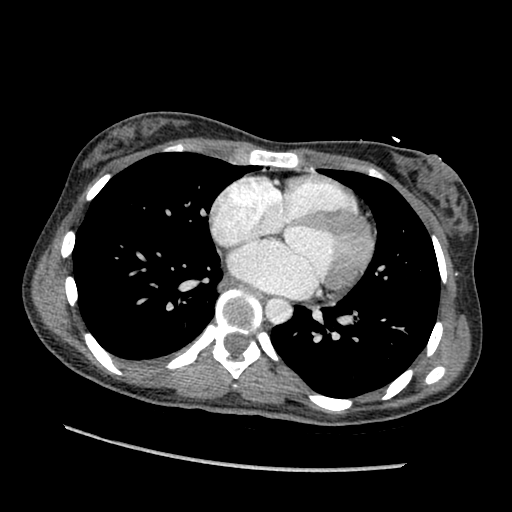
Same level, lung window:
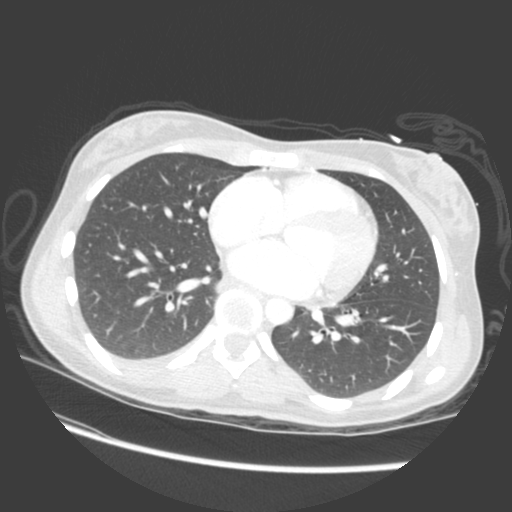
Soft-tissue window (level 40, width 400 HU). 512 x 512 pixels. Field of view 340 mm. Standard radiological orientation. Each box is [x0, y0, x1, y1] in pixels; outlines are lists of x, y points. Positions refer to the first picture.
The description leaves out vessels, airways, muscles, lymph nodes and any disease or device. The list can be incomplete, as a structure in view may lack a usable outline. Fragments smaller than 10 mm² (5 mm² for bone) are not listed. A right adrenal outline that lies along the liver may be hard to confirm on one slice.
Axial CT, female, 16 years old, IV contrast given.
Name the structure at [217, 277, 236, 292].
Esophagus.
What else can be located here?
- Right breast: outline 150,112 179,112 201,116 216,122 221,131 216,136 179,137 118,155 105,162 85,182 71,178 70,170 76,158 92,139 118,122
- Right lung: outline 164,152 191,152 255,169 227,185 216,196 209,211 201,212 207,218 221,270 213,316 209,322 191,341 175,351 157,357 127,359 105,349 84,322 78,305 72,252 76,233 90,203 108,181 135,162 with a hole 204,277 209,279 207,283 201,282 190,290 181,292 177,288 187,279 200,280
- Heart: outline 265,170 326,176 351,189 369,210 376,232 371,256 355,283 333,303 310,306 262,292 235,278 222,266 209,224 212,204 236,180
- Spinal canal: [223, 331, 249, 352]
- Left lung: outline 329,170 356,172 388,184 423,225 431,241 439,273 435,321 421,350 390,381 350,397 333,397 311,387 283,359 272,342 272,331 289,322 298,306 308,310 320,326 316,331 309,331 315,344 325,336 332,343 339,340 341,333 327,327 323,311 336,308 353,290 376,252 378,224 372,209 349,185 328,175 326,172 with a hole 381,263 386,265 386,269 377,278 373,271 with a hole 352,308 359,312 361,321 355,326 340,326 334,317 348,313 with a hole 388,325 407,325 410,335 392,330 with a hole 350,335 356,335 360,340 355,343
- Left breast: outline 341,141 377,142 437,155 459,177 473,204 477,220 477,238 473,246 467,251 455,249 432,209 418,195 377,164 339,152 336,147
- Bones: [61, 232, 74, 257]; [65, 277, 77, 305]; outline 86,334 89,334 96,341 109,356 111,362 120,373 117,374 110,371 99,362 86,343; outline 105,175 109,176 107,181 92,198 88,199 87,193 89,190 98,180; [168, 145, 182, 150]; outline 234,289 250,295 258,302 259,324 255,327 252,325 249,327 247,333 236,330 224,336 223,346 228,353 226,359 233,362 243,361 243,353 252,342 257,346 259,356 235,378 214,357 212,353 216,343 214,338 198,352 192,362 176,368 168,367 172,360 188,350 202,336 208,326 216,327 218,325 216,320 218,300 225,292; [249, 149, 297, 167]; outline 262,332 264,332 267,335 277,359 275,360 270,357 262,348 258,339 258,335; [310, 395, 351, 411]; [369, 169, 381, 177]; outline 408,370 411,370 412,374 406,385 396,394 387,399 383,399 389,386 398,377; [426, 367, 444, 383]; outline 438,322 442,326 442,334 437,347 432,354 428,355 428,341 435,325; outline 434,236 438,241 444,256 446,265 445,281 442,280 438,267 436,252 432,240
- Skin surface: outline 147,112 196,114 279,143 367,140 438,154 465,186 477,216 477,247 472,273 481,312 482,336 477,363 465,383 440,403 401,419 349,427 316,427 255,415 152,405 106,389 69,369 41,341 28,319 22,298 24,271 80,151 113,124